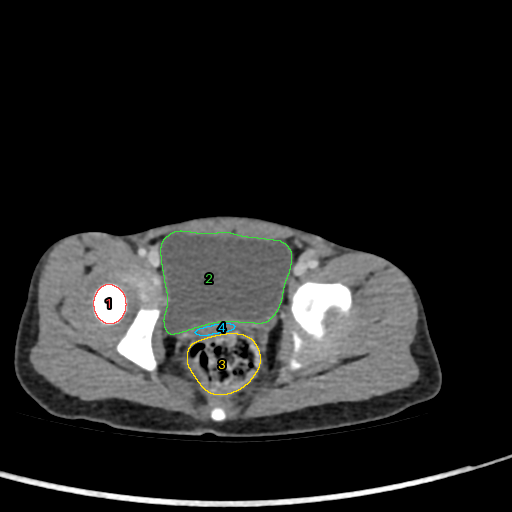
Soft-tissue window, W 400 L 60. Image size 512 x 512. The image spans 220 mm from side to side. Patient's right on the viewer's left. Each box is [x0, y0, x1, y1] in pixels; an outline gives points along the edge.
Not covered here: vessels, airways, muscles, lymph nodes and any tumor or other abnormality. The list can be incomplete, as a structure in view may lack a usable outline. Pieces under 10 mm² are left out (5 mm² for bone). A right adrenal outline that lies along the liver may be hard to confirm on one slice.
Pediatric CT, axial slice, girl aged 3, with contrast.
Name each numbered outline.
1: right femoral head
2: urinary bladder
3: rectum
4: uterus and cervix
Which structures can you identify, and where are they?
| Structure | Location |
|---|---|
| Urinary bladder | outline 180,230 230,232 285,243 291,251 291,264 275,314 262,323 219,321 179,333 168,333 163,321 167,293 160,247 166,236; about 20.4 cm² on this slice |
| Rectum | outline 226,333 243,334 251,338 259,350 260,363 250,381 240,389 227,394 213,394 205,390 191,372 187,364 187,351 190,345 198,340; about 6.6 cm² on this slice |
| Uterus and cervix | [194, 323, 235, 335] |
| Right femoral head | [93, 284, 126, 323]; about 2.0 cm² on this slice |
| Other bones | outline 142,309 155,309 158,311 158,316 155,321 150,339 153,358 155,361 155,366 151,370 146,369 127,358 117,349 118,344 126,335 139,311; [212, 408, 224, 419]; [292, 282, 351, 338] |
| Outer skin contour | outline 210,216 245,216 278,222 374,254 400,269 415,287 423,305 440,369 435,393 423,403 384,419 330,431 275,438 145,435 62,418 40,407 18,379 14,354 28,287 43,254 59,240 74,234 130,233 |